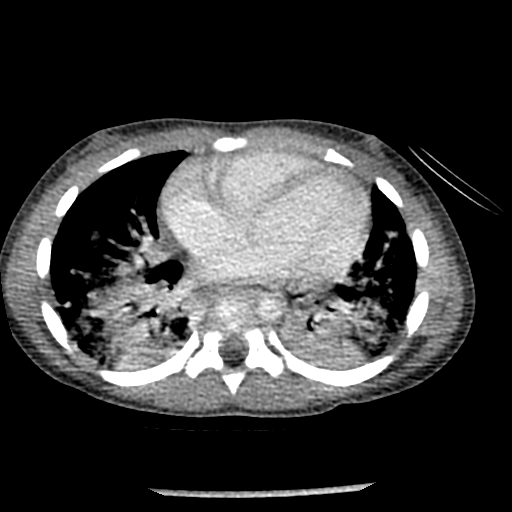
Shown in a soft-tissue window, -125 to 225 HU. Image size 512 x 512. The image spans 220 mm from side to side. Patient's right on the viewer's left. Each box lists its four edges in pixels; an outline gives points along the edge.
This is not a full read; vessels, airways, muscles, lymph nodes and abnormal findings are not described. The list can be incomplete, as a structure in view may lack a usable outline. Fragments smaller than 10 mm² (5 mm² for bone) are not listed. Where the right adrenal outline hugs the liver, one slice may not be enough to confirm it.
Axial CT image, girl aged 3, with intravenous and oral contrast.
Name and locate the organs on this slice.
The spinal canal is at left=217, top=334, right=248, bottom=360. Right lung: outline (178, 151) (184, 156) (167, 176) (155, 203) (156, 232) (152, 232) (143, 214) (131, 209) (132, 217) (125, 223) (130, 241) (121, 243) (108, 237) (106, 240) (111, 247) (100, 255) (99, 268) (80, 272) (84, 294) (75, 303) (59, 300) (52, 284) (52, 246) (60, 225) (79, 195) (105, 174) (124, 164); 15.9 cm². Left lung: outline (374, 190) (378, 190) (396, 208) (413, 250) (415, 279) (411, 298) (401, 317) (396, 316) (390, 306) (394, 292) (390, 281) (378, 279) (365, 267) (364, 251) (373, 229) (372, 192) with a hole (386, 229) (393, 230) (397, 234) (391, 240) (389, 247) (385, 249) (383, 243) (387, 240) (384, 233); 6.9 cm². The heart is at outline (254, 151) (284, 151) (308, 156) (350, 173) (363, 184) (369, 201) (367, 234) (358, 254) (344, 270) (300, 287) (210, 284) (190, 277) (187, 258) (169, 236) (161, 216) (161, 195) (167, 181) (182, 163) (191, 158); 43.9 cm². Bones: left=36, top=238, right=50, bottom=277; outline (43, 303) (46, 303) (59, 318) (66, 333) (66, 342) (69, 346) (69, 349) (64, 347) (55, 338) (49, 329) (42, 312); left=55, top=186, right=77, bottom=216; left=99, top=149, right=139, bottom=171; outline (194, 330) (197, 332) (198, 344) (188, 358) (193, 358) (202, 349) (205, 334) (216, 331) (221, 335) (221, 338) (217, 342) (217, 352) (222, 360) (220, 369) (205, 367) (194, 377) (191, 377) (186, 372) (187, 359) (176, 372) (152, 382) (132, 386) (122, 386) (113, 383) (105, 379) (101, 374) (102, 371) (133, 372) (157, 366) (174, 356) (175, 351) (179, 351) (184, 346); left=214, top=138, right=245, bottom=151; left=219, top=302, right=236, bottom=316; left=223, top=373, right=243, bottom=393; outline (254, 329) (258, 329) (262, 334) (265, 346) (274, 355) (281, 359) (281, 363) (283, 365) (282, 370) (275, 376) (273, 376) (261, 366) (251, 368) (245, 363) (245, 360) (249, 353) (249, 342) (245, 337) (245, 334) (246, 332); outline (271, 331) (275, 333) (283, 348) (294, 357) (321, 369) (343, 371) (358, 368) (387, 356) (392, 358) (384, 368) (367, 379) (346, 386) (332, 385) (306, 377) (288, 367) (284, 355) (270, 342) (269, 333); left=325, top=149, right=351, bottom=165; left=376, top=178, right=402, bottom=206; outline (423, 291) (425, 291) (428, 295) (427, 308) (417, 328) (412, 333) (409, 334) (407, 316) (416, 298); left=412, top=229, right=428, bottom=266. Skin surface at outline (160, 118) (316, 120) (365, 132) (405, 155) (443, 203) (471, 270) (473, 317) (454, 355) (433, 375) (404, 391) (300, 418) (183, 418) (147, 413) (94, 398) (39, 368) (19, 345) (1, 305) (1, 300) (4, 300) (0, 272) (1, 235) (40, 177) (74, 144) (105, 128).